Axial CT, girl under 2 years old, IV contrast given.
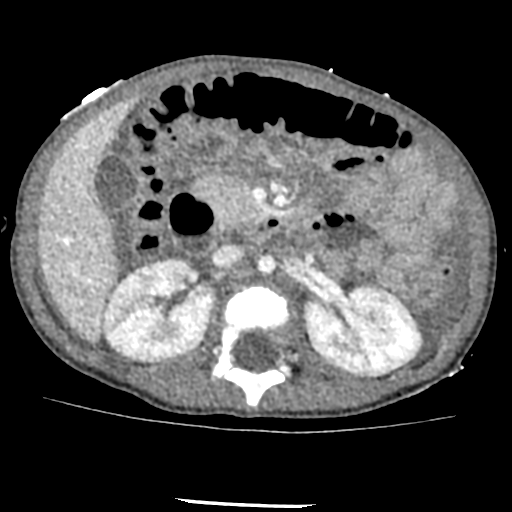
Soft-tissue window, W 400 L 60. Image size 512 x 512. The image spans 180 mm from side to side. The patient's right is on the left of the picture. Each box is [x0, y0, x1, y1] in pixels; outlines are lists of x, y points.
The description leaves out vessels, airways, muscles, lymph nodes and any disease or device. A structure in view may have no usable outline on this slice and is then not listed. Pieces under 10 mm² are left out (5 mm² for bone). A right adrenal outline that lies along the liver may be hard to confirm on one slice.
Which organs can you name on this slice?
Liver, gallbladder, right kidney, large intestine, small intestine, duodenum, pancreas, spinal canal and left kidney.
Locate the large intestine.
Outline 238,70 305,80 357,98 402,122 413,135 413,144 404,151 375,151 344,143 289,137 277,131 247,135 235,131 228,122 210,122 195,114 174,121 162,129 158,148 158,166 167,185 164,204 166,244 158,257 134,266 130,253 131,222 141,179 128,154 130,121 148,98 166,84; outline 444,262 451,265 455,271 455,288 450,293 437,300 426,311 415,312 412,309 408,298 410,289 426,269 435,264.
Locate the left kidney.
Outline 358,284 377,286 393,295 409,312 421,334 419,352 400,367 382,375 357,377 342,371 323,359 308,337 305,302 319,301 346,318 351,310 349,290.
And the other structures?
Liver: outline 142,93 145,95 141,102 121,123 112,142 98,155 89,172 89,193 94,205 108,218 117,268 117,281 103,309 101,338 98,342 91,342 82,338 67,321 44,278 38,254 42,200 50,169 65,141 107,109
Gallbladder: outline 106,152 114,152 124,157 133,166 139,177 139,188 133,202 129,206 114,212 106,212 98,207 93,198 90,185 93,168 98,159
Right kidney: outline 171,258 187,263 187,283 190,286 208,282 213,289 214,302 204,335 195,347 170,359 143,362 125,358 111,347 104,333 104,317 110,297 120,282 137,268
Small intestine: outline 193,116 209,124 226,123 242,136 260,137 274,132 293,140 344,145 373,153 404,153 419,140 424,142 442,162 461,203 463,230 456,259 428,265 411,283 402,300 376,283 358,281 349,286 338,283 320,269 312,247 344,228 362,223 362,217 347,205 293,205 292,188 288,183 273,180 250,187 230,172 206,173 196,177 188,188 169,190 160,165 162,133 168,126
Duodenum: outline 178,190 188,190 194,193 210,203 217,211 217,241 214,249 203,258 192,259 184,255 178,249 168,230 166,205 169,197; outline 335,205 348,208 361,221 343,226 330,233 325,239 313,242 297,241 284,232 256,244 249,243 244,236 262,214 286,212 298,206 323,208
Pancreas: outline 220,173 234,176 241,181 257,203 257,211 251,224 244,231 224,233 221,229 221,213 219,208 191,188 192,183 198,178
Spinal canal: [240, 338, 272, 368]
Bones: outline 255,286 266,288 280,298 285,304 287,316 276,326 256,326 241,330 231,345 231,363 236,368 251,373 284,368 286,374 282,381 269,387 255,404 250,404 244,391 232,381 217,376 214,368 222,347 222,334 226,326 226,306 237,293
Skin surface: outline 207,55 287,61 323,70 421,116 460,150 489,202 496,236 496,273 483,324 465,358 449,376 411,397 351,417 294,421 189,416 158,409 85,375 58,357 40,338 18,299 9,256 16,199 33,156 58,122 94,91 156,66